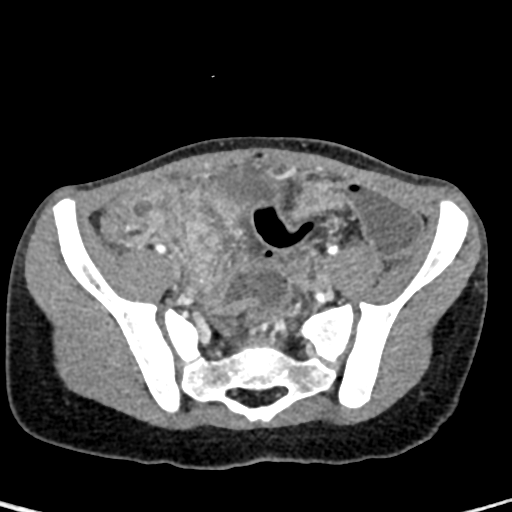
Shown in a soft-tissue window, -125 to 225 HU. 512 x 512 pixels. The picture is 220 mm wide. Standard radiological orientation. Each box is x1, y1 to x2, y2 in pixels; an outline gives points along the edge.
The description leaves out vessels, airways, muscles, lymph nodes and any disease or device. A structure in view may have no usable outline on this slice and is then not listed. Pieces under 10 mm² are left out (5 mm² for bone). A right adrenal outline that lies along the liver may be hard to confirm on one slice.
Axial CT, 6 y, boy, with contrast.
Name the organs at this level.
Small intestine, large intestine and urinary bladder.
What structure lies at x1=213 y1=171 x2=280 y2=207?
Urinary bladder.
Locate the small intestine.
Outline [162, 181, 207, 184, 218, 197, 236, 209, 237, 227, 222, 237, 223, 273, 207, 294, 198, 288, 166, 241, 149, 241, 136, 246, 124, 243, 127, 196, 141, 186].
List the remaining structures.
Large intestine: x1=100 y1=198 x2=124 y2=242; outline [317, 181, 361, 182, 389, 194, 420, 216, 423, 226, 421, 237, 407, 253, 384, 259, 367, 244, 360, 221, 348, 203, 342, 208, 309, 214, 303, 219, 313, 218, 316, 221, 307, 241, 320, 259, 319, 285, 309, 291, 293, 284, 292, 295, 281, 310, 259, 321, 249, 323, 244, 312, 238, 316, 214, 313, 210, 303, 228, 274, 239, 264, 258, 256, 263, 249, 252, 231, 252, 207, 276, 203, 286, 221, 295, 226, 302, 220, 292, 219, 294, 200, 308, 184]
Skeleton: outline [63, 199, 74, 202, 76, 223, 85, 251, 110, 288, 125, 300, 156, 307, 154, 319, 173, 359, 174, 379, 179, 393, 175, 410, 168, 411, 157, 402, 117, 320, 76, 279, 65, 262, 53, 211, 53, 207]; outline [169, 309, 195, 328, 198, 357, 207, 363, 226, 360, 249, 348, 271, 348, 296, 363, 316, 358, 333, 370, 335, 376, 326, 389, 295, 400, 267, 421, 259, 418, 250, 420, 220, 400, 196, 399, 182, 388, 187, 363, 177, 352, 168, 333, 165, 313] with a hole [274, 385, 285, 386, 288, 392, 268, 406, 249, 408, 225, 395, 230, 388, 265, 389]; x1=302 y1=304 x2=352 y2=361; outline [443, 201, 452, 202, 467, 218, 461, 245, 450, 263, 416, 290, 399, 309, 385, 339, 369, 399, 358, 407, 348, 407, 341, 403, 339, 392, 346, 363, 356, 340, 362, 313, 360, 303, 386, 305, 403, 293, 421, 269, 431, 249]
Outer skin contour: outline [232, 136, 299, 136, 349, 146, 399, 168, 452, 184, 477, 212, 488, 250, 487, 304, 481, 336, 456, 408, 424, 443, 392, 457, 349, 464, 280, 463, 208, 471, 134, 463, 71, 451, 34, 437, 12, 414, 0, 381, 0, 312, 16, 247, 38, 206, 51, 193, 65, 186, 117, 173, 191, 143]